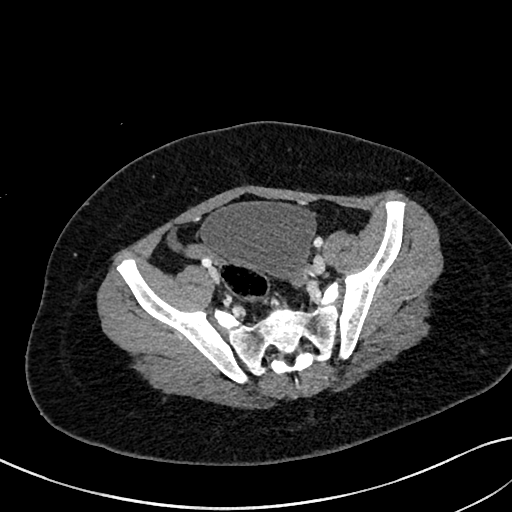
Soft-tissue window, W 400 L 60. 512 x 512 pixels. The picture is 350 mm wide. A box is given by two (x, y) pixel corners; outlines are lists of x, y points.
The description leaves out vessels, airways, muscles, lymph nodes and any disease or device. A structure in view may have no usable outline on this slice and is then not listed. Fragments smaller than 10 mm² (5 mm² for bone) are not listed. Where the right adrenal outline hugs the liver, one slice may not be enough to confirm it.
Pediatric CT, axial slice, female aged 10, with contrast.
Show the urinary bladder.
Outline (243, 201) (284, 202) (303, 207) (315, 215) (316, 230) (305, 270) (299, 278) (287, 280) (269, 275) (221, 255) (202, 240) (200, 227) (212, 212).
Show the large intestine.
Outline (227, 263) (244, 266) (261, 273) (267, 279) (269, 284) (268, 295) (264, 299) (256, 301) (241, 299) (234, 295) (224, 285) (220, 277) (219, 266).
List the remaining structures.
- Skeleton: outline (127, 259) (135, 262) (149, 288) (167, 304) (179, 311) (205, 313) (205, 318) (229, 346) (235, 362) (245, 375) (246, 379) (243, 382) (240, 383) (226, 375) (181, 332) (155, 318) (140, 305) (117, 269); outline (333, 283) (337, 284) (338, 294) (328, 304) (334, 306) (337, 316) (334, 321) (335, 329) (330, 353) (323, 360) (317, 359) (322, 354) (320, 348) (302, 334) (293, 350) (289, 352) (269, 343) (259, 360) (263, 372) (254, 373) (231, 343) (230, 331) (221, 325) (214, 315) (217, 310) (232, 315) (238, 324) (230, 329) (236, 330) (242, 326) (253, 328) (277, 310) (314, 312) (325, 306) (321, 300); outline (305, 353) (311, 354) (313, 356) (313, 359) (307, 367) (301, 370) (293, 369) (278, 373) (271, 366) (272, 362) (276, 360) (282, 361) (287, 366) (292, 367) (296, 363) (296, 358) (300, 354); outline (389, 201) (404, 203) (400, 248) (395, 259) (378, 282) (355, 345) (351, 353) (344, 358) (340, 354) (340, 316) (346, 290) (345, 279) (347, 276) (365, 269) (377, 253) (385, 232) (387, 221) (385, 205)
- Outer skin contour: outline (256, 121) (324, 128) (404, 152) (435, 171) (508, 237) (511, 242) (510, 373) (470, 399) (364, 445) (333, 455) (267, 467) (231, 469) (128, 459) (72, 439) (40, 413) (28, 389) (25, 371) (26, 348) (40, 305) (46, 268) (60, 234) (89, 196) (136, 158) (185, 136)